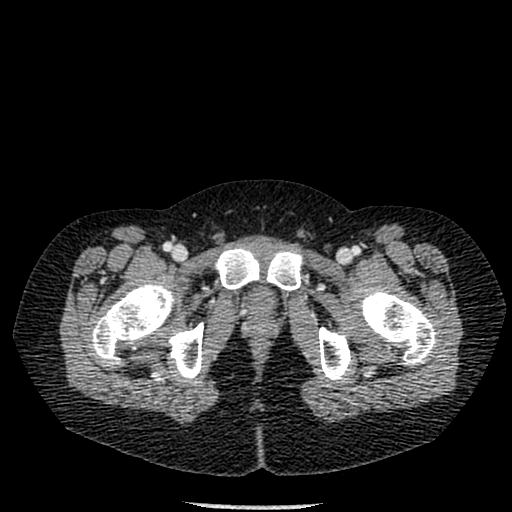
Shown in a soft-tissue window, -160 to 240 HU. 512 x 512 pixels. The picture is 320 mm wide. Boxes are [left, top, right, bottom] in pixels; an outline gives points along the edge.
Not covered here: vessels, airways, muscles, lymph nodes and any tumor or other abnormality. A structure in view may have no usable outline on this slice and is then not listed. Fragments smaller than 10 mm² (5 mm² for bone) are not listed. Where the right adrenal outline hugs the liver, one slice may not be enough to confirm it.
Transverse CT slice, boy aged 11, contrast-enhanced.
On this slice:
| Label | Position |
|---|---|
| Right proximal femur | outline 145,286 157,286 167,291 171,299 171,306 166,317 155,329 146,334 117,340 114,345 114,359 101,358 93,343 95,326 108,310 133,291; about 12.6 cm² on this slice |
| Urinary bladder | [248, 286, 276, 317]; about 3.0 cm² on this slice |
| Rectum | [251, 336, 269, 361]; about 1.4 cm² on this slice |
| Prostate | [253, 320, 268, 334] |
| Left proximal femur | outline 377,293 389,294 407,302 428,320 433,330 433,344 424,358 415,362 404,361 402,357 410,346 409,343 406,341 398,343 391,341 378,333 368,323 364,315 364,304 370,296; about 11.5 cm² on this slice |
| Other bones | [110, 358, 127, 367]; [170, 324, 203, 378]; [217, 249, 259, 289]; [267, 252, 301, 289]; [318, 328, 350, 379] |
| Outer skin contour | outline 260,179 303,184 351,208 395,205 431,210 455,222 473,239 493,270 504,306 501,326 489,359 459,410 436,436 418,447 360,467 316,475 277,475 260,471 239,477 219,477 187,473 126,455 69,429 34,383 14,336 14,322 24,287 47,245 68,224 91,213 124,208 164,208 210,186 |